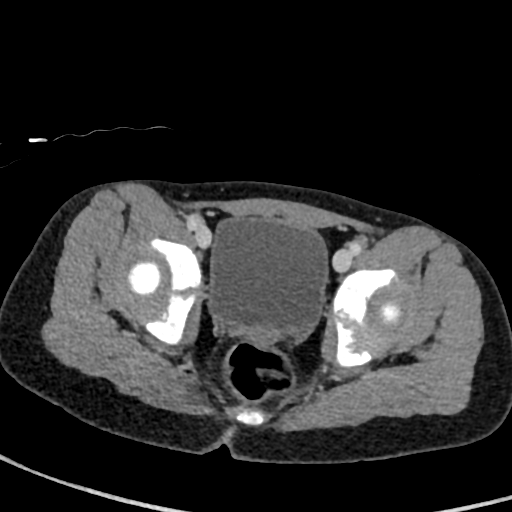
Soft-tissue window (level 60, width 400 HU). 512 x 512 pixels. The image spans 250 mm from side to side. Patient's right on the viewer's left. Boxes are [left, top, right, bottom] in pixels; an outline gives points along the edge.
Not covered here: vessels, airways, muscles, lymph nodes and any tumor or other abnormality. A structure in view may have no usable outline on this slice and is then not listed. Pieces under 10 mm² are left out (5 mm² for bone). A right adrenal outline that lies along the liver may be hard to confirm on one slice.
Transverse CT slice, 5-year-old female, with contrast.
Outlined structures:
[{"structure": "bladder", "location": ["outline 240,217 291,222 314,231 322,238 326,277 321,312 313,325 293,331 245,327 225,321 213,312 209,294 216,230 224,220"], "area": "area 28.0 cm²"},
{"structure": "rectum", "location": ["outline 244,341 275,347 284,352 295,376 295,384 290,391 275,393 258,402 244,401 231,391 224,378 224,360 233,346"], "area": "area 8.1 cm²"},
{"structure": "uterus with cervix", "location": ["[243, 329, 281, 344]"], "area": "area 1.0 cm²"},
{"structure": "upper right femur", "location": ["[128, 262, 159, 293]"], "area": "area 2.0 cm²"},
{"structure": "upper left femur", "location": ["[381, 303, 400, 322]"]},
{"structure": "remaining bones", "location": ["outline 174,296 179,296 182,298 191,297 193,301 186,315 180,337 177,341 170,343 160,339 153,334 148,329 147,325 150,322 159,322 164,319 168,311 170,300", "outline 156,239 183,245 192,252 197,261 199,269 199,282 196,285 182,289 175,289 173,287 172,271 170,265 166,257 155,248 152,243", "[239, 413, 261, 423]", "outline 360,270 391,270 393,272 393,276 387,284 377,288 367,298 363,317 360,321 356,321 337,311 334,308 334,300 346,278", "outline 338,324 341,324 351,332 352,340 349,344 349,348 354,353 357,354 366,352 369,355 368,360 357,365 343,365 338,360"]},
{"structure": "body surface (skin)", "location": ["outline 120,180 255,181 314,188 407,214 452,236 484,264 510,311 510,417 487,436 450,449 377,461 289,465 245,461 221,451 185,453 133,441 88,425 29,392 1,371 1,294 47,222 68,199 92,186"]}]